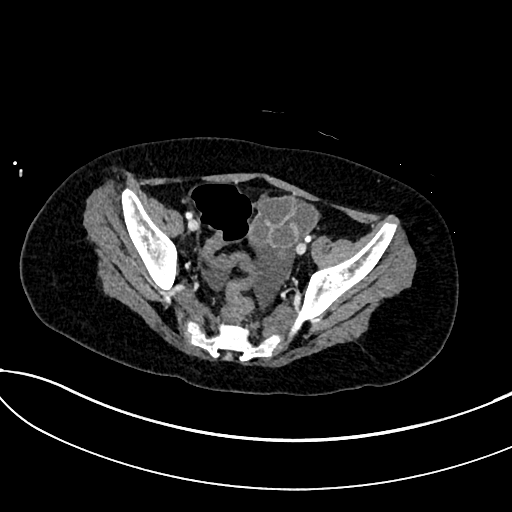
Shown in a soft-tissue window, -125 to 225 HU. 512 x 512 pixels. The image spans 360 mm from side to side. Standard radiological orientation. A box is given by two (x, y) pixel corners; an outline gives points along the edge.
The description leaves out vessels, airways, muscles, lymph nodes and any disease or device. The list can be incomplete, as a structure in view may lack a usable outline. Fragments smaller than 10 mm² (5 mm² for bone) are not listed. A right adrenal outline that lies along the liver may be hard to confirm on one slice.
Pediatric CT, axial slice, male, 12 years old, with contrast.
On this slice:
| Label | Position |
|---|---|
| Small bowel | outline (286, 194) (315, 206) (320, 215) (317, 223) (293, 245) (287, 255) (273, 256) (265, 253) (258, 246) (250, 245) (248, 236) (252, 221) (258, 214) (257, 201) (264, 195) (276, 198) |
| Large bowel | outline (201, 182) (238, 186) (252, 202) (247, 234) (213, 253) (217, 256) (222, 252) (229, 254) (236, 249) (244, 250) (250, 254) (257, 270) (255, 284) (250, 288) (241, 289) (241, 295) (227, 303) (225, 293) (228, 281) (242, 279) (247, 274) (238, 266) (233, 267) (230, 272) (225, 272) (208, 267) (203, 262) (200, 251) (215, 232) (200, 222) (199, 215) (188, 197) (190, 189) |
| Rectum | (221, 297)-(254, 323) |
| Bone | outline (126, 189) (134, 193) (151, 221) (171, 241) (176, 249) (175, 276) (169, 289) (161, 288) (153, 280) (130, 237) (122, 206) (122, 193); outline (191, 322) (196, 325) (197, 329) (206, 340) (211, 340) (218, 337) (221, 333) (220, 328) (223, 325) (237, 326) (246, 330) (246, 341) (252, 348) (258, 348) (272, 336) (277, 336) (279, 341) (271, 350) (271, 354) (267, 356) (254, 356) (242, 361) (240, 357) (244, 353) (241, 350) (219, 347) (216, 350) (218, 355) (214, 357) (205, 348) (192, 343) (193, 335) (188, 330) (188, 325); outline (385, 223) (394, 224) (395, 230) (375, 265) (319, 315) (303, 320) (293, 331) (312, 275) (353, 257) |
| Body surface (skin) | outline (200, 136) (332, 154) (385, 174) (424, 196) (439, 212) (449, 230) (458, 276) (453, 325) (434, 358) (409, 377) (382, 387) (362, 387) (328, 395) (244, 395) (202, 389) (178, 379) (126, 367) (89, 351) (43, 323) (32, 309) (22, 286) (20, 255) (30, 224) (51, 194) (73, 172) (107, 152) (146, 142) |